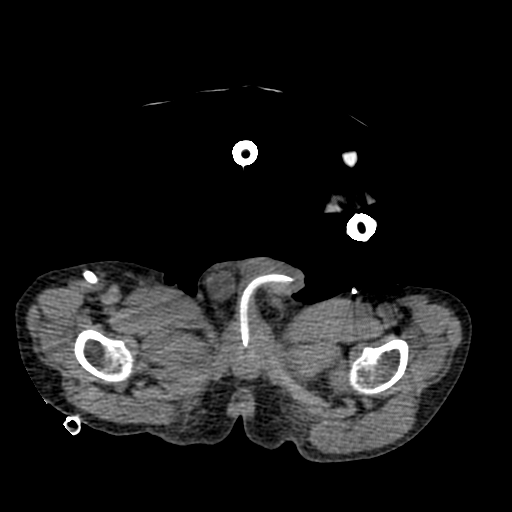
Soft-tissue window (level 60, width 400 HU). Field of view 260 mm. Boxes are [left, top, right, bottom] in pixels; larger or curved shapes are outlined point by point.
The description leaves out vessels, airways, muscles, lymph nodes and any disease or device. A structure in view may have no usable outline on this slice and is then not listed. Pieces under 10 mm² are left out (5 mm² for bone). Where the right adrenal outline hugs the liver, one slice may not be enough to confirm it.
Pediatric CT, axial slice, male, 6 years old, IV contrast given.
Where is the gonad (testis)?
At [205, 270, 236, 298]; 1.9 cm².
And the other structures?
- Right proximal femur: [74, 330, 132, 381]; 5.7 cm²
- Left proximal femur: [350, 339, 408, 393]; 5.9 cm²
- Skin surface: outline 253,257 276,259 296,269 303,292 292,293 291,297 304,304 314,304 318,299 381,284 435,288 451,294 462,303 471,323 465,363 443,404 415,436 375,457 318,462 302,455 290,440 277,447 255,443 245,433 241,415 223,439 209,444 182,445 150,435 118,435 89,429 76,419 62,416 39,391 18,346 16,307 24,291 41,275 90,262 130,262 156,271 168,286 175,285 193,297 198,291 199,279 209,268 222,262